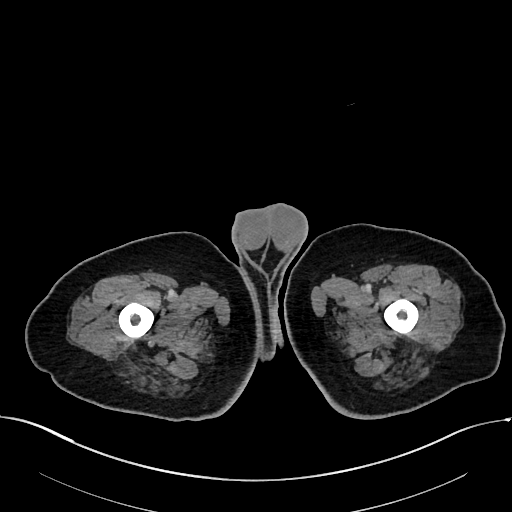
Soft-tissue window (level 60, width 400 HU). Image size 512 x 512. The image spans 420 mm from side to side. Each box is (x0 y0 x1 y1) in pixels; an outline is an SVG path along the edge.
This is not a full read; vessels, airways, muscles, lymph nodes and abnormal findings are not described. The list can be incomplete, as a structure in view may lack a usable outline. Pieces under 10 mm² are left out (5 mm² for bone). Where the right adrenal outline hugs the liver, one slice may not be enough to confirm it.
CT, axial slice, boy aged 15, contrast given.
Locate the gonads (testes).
Outline M251 209L261 210L267 218V237L265 242L262 246L254 250H249L242 246L238 241L235 233V218L237 214L244 210Z; outline M282 204L295 208L302 213L305 219V227L300 238L287 251H282L275 245L270 230L272 212L276 206Z.
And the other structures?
Bones: outline M130 303H138L146 307L153 315V321L149 329L144 334L138 337L128 336L120 327L118 321L121 311Z; outline M400 299H404L412 303L417 309L418 313L417 321L414 326L406 333H401L393 329L384 318V312L387 307Z
Skin surface: outline M273 204H286L297 209L305 217L311 236L350 224H371L418 232L458 250L487 281L503 317L505 333L495 371L412 411L379 419H358L337 411L292 352L283 346L257 367L226 411L208 419L172 421L114 411L75 397L61 389L32 362L25 339L28 319L56 281L80 262L128 242L169 232L198 234L231 256L235 250L232 243L235 213Z